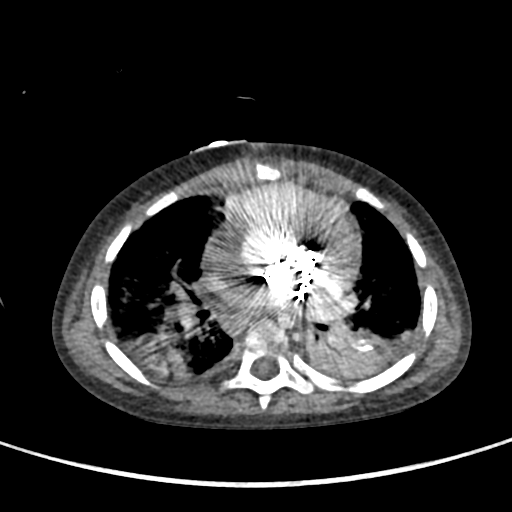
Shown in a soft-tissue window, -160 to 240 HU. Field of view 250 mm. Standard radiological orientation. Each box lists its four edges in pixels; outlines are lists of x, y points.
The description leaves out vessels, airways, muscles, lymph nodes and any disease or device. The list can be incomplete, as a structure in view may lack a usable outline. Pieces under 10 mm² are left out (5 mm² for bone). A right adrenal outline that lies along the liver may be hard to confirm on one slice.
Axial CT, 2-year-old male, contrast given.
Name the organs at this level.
Right lung, heart, esophagus, spinal canal and left lung.
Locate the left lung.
Outline (358, 202) (380, 213) (395, 228) (411, 255) (420, 298) (413, 327) (385, 334) (356, 320) (358, 313) (368, 309) (371, 304) (370, 299) (362, 297) (357, 289) (362, 276) (364, 250) (363, 230) (352, 210) (352, 206).
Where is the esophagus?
At left=232, top=316, right=249, bottom=334.
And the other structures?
- Right lung: outline (192, 196) (206, 197) (218, 214) (217, 224) (201, 255) (200, 274) (191, 281) (176, 278) (170, 283) (175, 301) (152, 331) (124, 336) (112, 320) (108, 303) (112, 265) (128, 237) (146, 220) (175, 202); left=182, top=327, right=232, bottom=373
- Heart: outline (282, 182) (294, 182) (312, 192) (337, 198) (346, 203) (356, 219) (361, 256) (351, 287) (355, 302) (348, 313) (337, 319) (305, 320) (284, 312) (261, 316) (242, 313) (224, 303) (208, 283) (206, 271) (210, 249) (234, 200) (251, 188)
- Spinal canal: left=253, top=358, right=278, bottom=379
- Bones: left=91, top=286, right=105, bottom=325; left=106, top=227, right=129, bottom=260; outline (108, 343) (114, 345) (137, 368) (145, 379) (144, 382) (139, 381) (130, 375) (116, 363) (107, 350) (106, 345); left=148, top=194, right=175, bottom=213; outline (258, 349) (261, 350) (262, 353) (252, 362) (249, 368) (250, 373) (254, 377) (264, 381) (275, 377) (280, 371) (279, 359) (283, 358) (298, 375) (309, 382) (311, 380) (309, 376) (294, 365) (294, 358) (296, 356) (317, 372) (330, 378) (336, 388) (325, 389) (313, 384) (311, 389) (304, 393) (289, 386) (282, 386) (273, 391) (268, 396) (266, 404) (262, 405) (260, 401) (261, 395) (255, 390) (249, 387) (232, 387) (229, 385) (229, 382) (240, 370) (243, 355) (248, 351) (254, 352); left=247, top=333, right=259, bottom=346; outline (409, 355) (413, 356) (411, 364) (405, 371) (392, 381) (370, 391) (354, 391) (352, 389) (358, 383) (380, 374); left=357, top=189, right=379, bottom=206; left=408, top=237, right=425, bottom=265; left=423, top=287, right=437, bottom=332
- Skin surface: outline (248, 140) (317, 146) (364, 162) (404, 188) (433, 219) (461, 276) (471, 317) (471, 339) (465, 362) (455, 378) (435, 396) (398, 413) (350, 423) (293, 429) (206, 429) (155, 423) (119, 411) (85, 389) (64, 366) (52, 336) (54, 303) (66, 267) (96, 215) (129, 184) (179, 156)